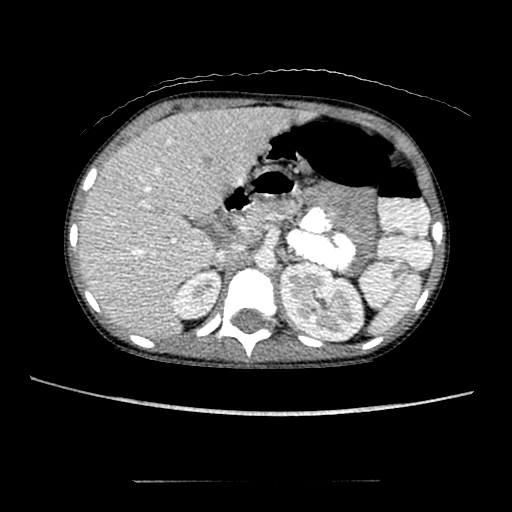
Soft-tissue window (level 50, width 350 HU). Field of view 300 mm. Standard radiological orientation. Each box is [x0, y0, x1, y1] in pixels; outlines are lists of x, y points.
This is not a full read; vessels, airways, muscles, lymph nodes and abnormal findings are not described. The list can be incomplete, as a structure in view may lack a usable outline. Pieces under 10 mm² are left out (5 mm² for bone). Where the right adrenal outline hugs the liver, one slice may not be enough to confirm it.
Pediatric CT, axial slice, 7-year-old boy, IV contrast given.
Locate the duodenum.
At [221, 181, 256, 214].
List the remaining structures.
- Vertebral canal: [234, 309, 263, 333]
- Liver: outline 252,107 303,109 314,113 278,129 243,177 220,198 217,207 193,222 194,228 211,238 215,252 210,263 182,280 172,291 169,305 181,324 181,331 167,339 156,340 118,325 106,314 87,285 78,254 82,213 104,167 121,148 162,118 186,112
- Spleen: outline 409,275 417,275 421,279 420,292 412,307 395,325 384,333 378,336 373,336 368,333 366,327 389,303 402,282
- Stomach: [249, 164, 299, 197]
- Pancreas: outline 274,199 295,200 297,204 295,214 288,215 278,211 270,211 264,216 268,223 268,227 265,230 257,230 250,226 246,219 248,211 259,202
- Small bowel: outline 318,179 349,189 375,189 375,248 369,261 353,277 336,273 317,262 300,259 286,243 286,232 306,210 300,190
- Large bowel: outline 309,119 356,124 390,140 396,148 394,160 415,174 421,197 429,210 431,224 428,237 433,248 430,266 406,274 388,300 375,311 366,303 358,277 378,248 377,188 374,185 341,185 314,173 302,173 290,162 254,164 274,135
- Right kidney: [172, 270, 221, 319]
- Left kidney: outline 295,264 318,266 333,278 344,278 355,287 364,310 364,324 357,333 343,341 322,340 302,332 291,322 282,301 280,277 286,267
- Bone: [70, 224, 77, 246]; [83, 169, 96, 190]; [85, 291, 99, 311]; [131, 335, 153, 347]; [197, 314, 220, 335]; outline 246,269 257,270 269,279 272,285 273,304 275,306 274,312 270,315 265,315 256,308 242,307 230,317 229,322 246,334 252,334 261,329 269,332 270,334 266,338 260,339 254,344 249,355 236,337 219,336 223,324 222,318 224,316 224,305 229,285 239,272; [299, 335, 321, 346]; [363, 337, 382, 349]; [415, 290, 427, 310]; [432, 222, 442, 242]
- Body surface (skin): outline 193,87 346,100 387,116 414,140 427,160 445,202 449,257 445,277 433,305 399,345 376,359 351,365 298,369 203,367 157,361 122,351 107,341 90,322 74,294 64,258 64,223 74,185 98,148 138,109 161,95